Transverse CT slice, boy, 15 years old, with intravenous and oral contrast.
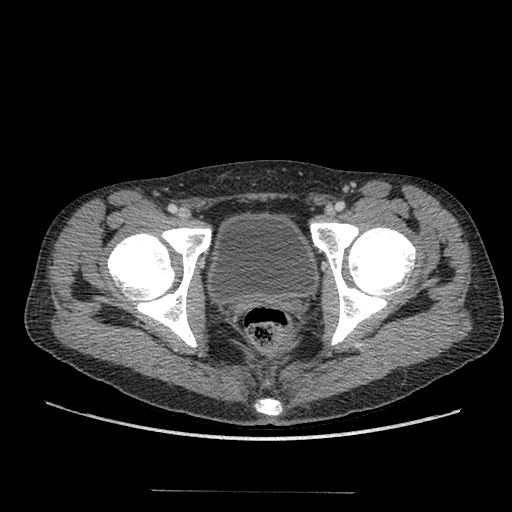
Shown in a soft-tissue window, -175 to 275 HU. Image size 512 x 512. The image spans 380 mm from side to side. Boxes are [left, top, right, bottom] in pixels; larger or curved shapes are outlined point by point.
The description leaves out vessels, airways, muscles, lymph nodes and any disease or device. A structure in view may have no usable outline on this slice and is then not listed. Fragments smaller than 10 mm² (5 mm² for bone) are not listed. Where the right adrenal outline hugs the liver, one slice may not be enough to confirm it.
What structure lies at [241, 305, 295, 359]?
Rectum.
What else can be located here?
Right femoral head: outline 136,234 149,234 156,238 167,250 173,269 173,277 169,285 151,299 140,300 128,296 117,285 108,269 108,260 114,248 124,239
Urinary bladder: outline 245,213 282,216 299,229 318,272 317,286 310,295 293,302 251,298 219,303 210,297 207,277 219,227 228,217
Left femoral head: outline 376,227 388,228 401,233 412,243 416,251 415,266 407,283 401,289 386,295 362,289 356,283 349,268 350,252 355,241 364,232
Other bones: outline 182,227 208,228 211,233 209,245 196,259 186,295 186,316 195,339 196,345 194,347 187,344 169,327 142,313 137,308 140,302 154,298 156,300 172,294 180,286 183,278 182,255 162,237 162,233 169,229; [256, 399, 281, 415]; outline 325,222 347,223 358,229 357,235 343,252 341,276 345,284 349,288 379,295 386,301 380,310 363,319 341,341 334,344 332,344 332,338 339,319 338,289 328,257 323,250 314,244 310,229 313,223
Skin surface: outline 256,160 289,160 350,172 413,176 448,192 473,221 499,287 503,315 499,332 489,350 387,407 288,429 270,429 234,427 143,403 63,363 31,339 24,313 40,248 54,219 71,202 89,192 121,182